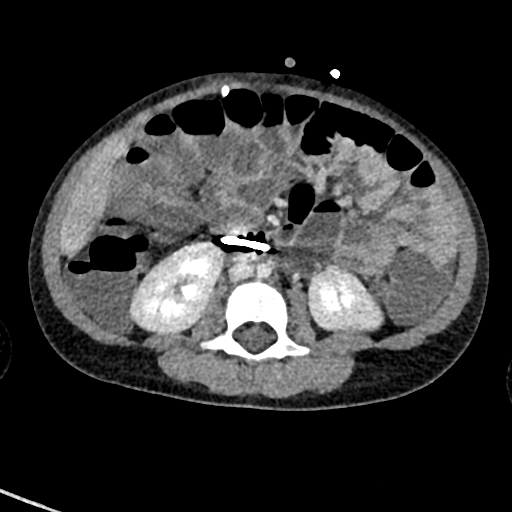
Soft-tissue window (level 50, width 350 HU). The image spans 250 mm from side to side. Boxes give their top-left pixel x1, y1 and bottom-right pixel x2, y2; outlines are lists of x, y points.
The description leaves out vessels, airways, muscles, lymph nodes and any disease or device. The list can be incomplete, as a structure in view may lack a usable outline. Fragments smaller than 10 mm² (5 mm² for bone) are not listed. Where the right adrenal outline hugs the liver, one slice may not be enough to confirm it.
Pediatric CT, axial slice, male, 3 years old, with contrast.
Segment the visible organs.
- Liver: outline [137, 125, 133, 137, 111, 166, 103, 209, 95, 228, 80, 246, 68, 253, 63, 253, 60, 243, 61, 229, 76, 182, 103, 148]
- Duodenum: x1=205 y1=230 x2=286 y2=259
- Small bowel: outline [297, 93, 339, 102, 372, 114, 422, 150, 437, 172, 455, 214, 457, 239, 454, 256, 439, 261, 427, 251, 403, 245, 391, 255, 385, 273, 380, 276, 334, 264, 326, 264, 308, 277, 282, 269, 280, 264, 288, 255, 288, 248, 275, 229, 284, 217, 287, 200, 284, 192, 276, 196, 264, 213, 262, 222, 255, 227, 212, 229, 207, 225, 199, 197, 206, 178, 213, 172, 226, 170, 237, 148, 252, 140, 267, 116, 287, 97]
- Large bowel: outline [234, 87, 274, 91, 284, 98, 265, 115, 255, 135, 237, 145, 225, 168, 209, 168, 203, 179, 189, 188, 201, 211, 201, 220, 187, 235, 151, 246, 151, 261, 138, 278, 128, 306, 132, 328, 125, 333, 116, 333, 101, 326, 71, 297, 64, 281, 63, 267, 72, 253, 88, 243, 102, 220, 114, 164, 154, 114, 182, 100, 215, 97]; outline [406, 248, 424, 252, 437, 262, 453, 259, 454, 270, 449, 287, 434, 310, 416, 323, 401, 325, 390, 318, 385, 302, 372, 294, 370, 284, 375, 279, 383, 279, 388, 283, 392, 258, 397, 252]
- Right kidney: outline [197, 243, 208, 244, 222, 258, 220, 271, 198, 318, 189, 326, 176, 331, 155, 331, 140, 325, 132, 317, 130, 307, 144, 278, 174, 252]
- Left kidney: outline [328, 269, 345, 270, 356, 277, 381, 311, 382, 321, 378, 327, 361, 330, 330, 330, 322, 327, 315, 320, 308, 304, 309, 283, 314, 275]
- Bone: outline [253, 282, 265, 284, 279, 294, 284, 303, 287, 317, 285, 333, 295, 344, 304, 347, 307, 350, 305, 353, 282, 357, 255, 357, 273, 345, 278, 339, 278, 334, 267, 322, 254, 320, 241, 323, 231, 332, 231, 337, 251, 357, 229, 353, 220, 348, 212, 349, 206, 345, 228, 330, 226, 311, 232, 293, 239, 286]
- Body surface (skin): x1=1 y1=326 x2=11 y2=371; outline [273, 71, 325, 80, 368, 96, 416, 128, 457, 169, 481, 216, 489, 250, 487, 294, 469, 344, 444, 373, 416, 391, 378, 403, 319, 411, 206, 405, 115, 385, 79, 371, 54, 350, 42, 332, 28, 283, 30, 238, 52, 181, 91, 134, 125, 108, 157, 90, 216, 72]